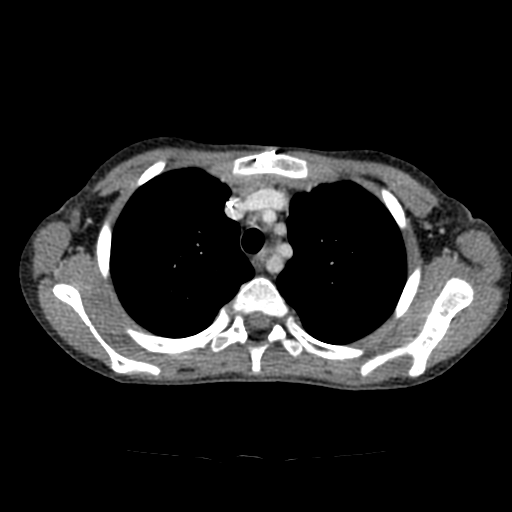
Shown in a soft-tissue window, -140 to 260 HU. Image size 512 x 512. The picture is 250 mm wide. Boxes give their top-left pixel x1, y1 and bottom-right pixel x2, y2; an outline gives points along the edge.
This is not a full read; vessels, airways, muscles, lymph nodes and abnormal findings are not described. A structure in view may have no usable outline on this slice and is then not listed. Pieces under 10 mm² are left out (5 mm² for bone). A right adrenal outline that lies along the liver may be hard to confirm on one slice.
Transverse CT slice, 8-year-old female, contrast-enhanced.
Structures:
[{"structure": "right lung", "location": ["outline [186, 168, 200, 170, 229, 189, 223, 213, 239, 227, 239, 249, 251, 265, 253, 275, 239, 285, 206, 327, 191, 335, 169, 337, 151, 331, 128, 312, 112, 278, 110, 256, 118, 219, 136, 191, 158, 176]"], "area": "area 41.5 cm²"},
{"structure": "vertebral canal", "location": ["x1=247 y1=313 x2=269 y2=330"]},
{"structure": "esophagus", "location": ["x1=251 y1=245 x2=273 y2=273"]},
{"structure": "left lung", "location": ["outline [339, 182, 358, 185, 389, 213, 403, 243, 405, 281, 395, 306, 375, 328, 346, 343, 329, 343, 308, 332, 276, 281, 294, 255, 294, 248, 288, 240, 292, 199, 298, 194, 308, 194, 322, 184]"], "area": "area 37.2 cm²"},
{"structure": "bone", "location": ["outline [58, 284, 69, 285, 77, 290, 84, 312, 90, 323, 103, 341, 117, 354, 127, 359, 155, 366, 159, 370, 159, 372, 157, 374, 154, 374, 148, 371, 141, 371, 136, 369, 125, 372, 115, 371, 112, 367, 112, 362, 109, 354, 92, 333, 90, 327, 69, 304, 61, 300, 54, 294, 53, 288]", "x1=97 y1=226 x2=110 y2=274", "outline [222, 310, 224, 310, 227, 315, 228, 321, 221, 331, 227, 331, 233, 325, 236, 317, 239, 316, 246, 332, 246, 338, 242, 342, 238, 339, 216, 351, 212, 348, 212, 338, 202, 347, 194, 347, 176, 354, 151, 351, 139, 344, 130, 333, 131, 330, 144, 335, 163, 338, 186, 338, 194, 336, 208, 328, 217, 319]", "x1=138 y1=162 x2=164 y2=183", "x1=234 y1=154 x2=307 y2=177", "x1=234 y1=278 x2=287 y2=315", "x1=251 y1=347 x2=264 y2=371", "x1=268 y1=325 x2=285 y2=340", "outline [289, 318, 291, 318, 297, 326, 314, 339, 326, 344, 343, 346, 358, 350, 359, 353, 352, 358, 330, 359, 311, 352, 302, 346, 299, 353, 293, 355, 284, 344, 286, 341, 298, 341, 288, 327, 287, 322]", "outline [452, 278, 463, 280, 470, 286, 473, 292, 472, 299, 468, 305, 451, 318, 445, 333, 429, 353, 423, 371, 417, 375, 410, 374, 415, 356, 413, 353, 405, 351, 388, 358, 366, 374, 362, 374, 361, 368, 367, 362, 404, 348, 419, 336, 435, 301, 446, 283]", "x1=382 y1=191 x2=405 y2=225", "outline [416, 271, 419, 273, 419, 281, 416, 291, 407, 310, 403, 314, 399, 315, 397, 306, 400, 297, 406, 282]"]},
{"structure": "body surface (skin)", "location": ["outline [156, 137, 323, 150, 367, 149, 400, 158, 424, 172, 486, 223, 510, 248, 510, 300, 495, 325, 461, 359, 436, 377, 409, 387, 359, 391, 284, 382, 145, 385, 116, 381, 101, 375, 66, 353, 37, 321, 22, 292, 20, 260, 37, 226, 72, 196, 107, 159, 131, 144]"]}]